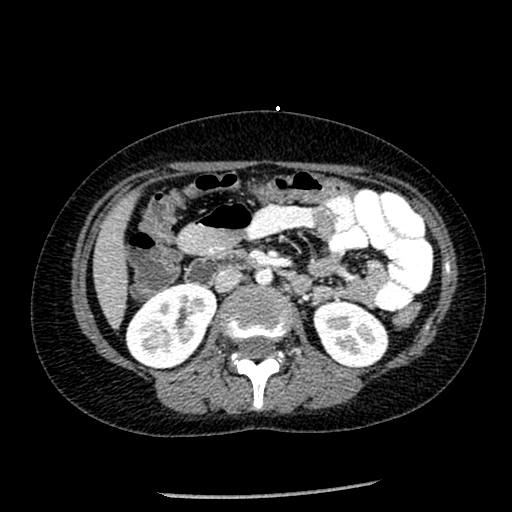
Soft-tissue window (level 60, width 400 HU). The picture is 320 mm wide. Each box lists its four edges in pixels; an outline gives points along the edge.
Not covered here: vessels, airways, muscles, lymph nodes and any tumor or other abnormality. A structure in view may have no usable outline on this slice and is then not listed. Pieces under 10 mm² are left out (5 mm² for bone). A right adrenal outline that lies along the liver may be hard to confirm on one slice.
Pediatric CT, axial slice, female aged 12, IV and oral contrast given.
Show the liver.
Outline (140, 187) (143, 189) (129, 217) (122, 240) (127, 272) (127, 296) (121, 323) (116, 331) (106, 318) (96, 292) (95, 247) (100, 227) (111, 208) (122, 196).
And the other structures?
Vertebral canal: left=236, top=334, right=278, bottom=361
Duodenum: outline (234, 253) (245, 254) (260, 264) (273, 266) (284, 270) (291, 270) (294, 275) (291, 278) (284, 279) (270, 268) (248, 270) (224, 267) (218, 271) (211, 286) (184, 281) (183, 275) (185, 271) (196, 258)
Small bowel: outline (362, 188) (380, 193) (387, 191) (404, 198) (425, 219) (425, 236) (433, 247) (432, 272) (425, 290) (394, 311) (377, 310) (342, 298) (326, 299) (313, 307) (311, 289) (299, 296) (288, 282) (298, 273) (303, 273) (312, 258) (323, 258) (328, 252) (326, 242) (309, 229) (294, 227) (278, 231) (242, 243) (222, 254) (185, 252) (175, 242) (185, 224) (225, 202) (243, 202) (255, 213) (272, 204) (314, 206) (333, 195) (353, 196)
Large bowel: outline (227, 172) (237, 174) (240, 179) (238, 188) (204, 193) (174, 213) (177, 222) (171, 231) (171, 242) (182, 261) (177, 277) (138, 307) (130, 307) (129, 283) (134, 274) (126, 259) (125, 241) (138, 227) (140, 214) (150, 196) (157, 191) (164, 192) (183, 186) (200, 174) (220, 175); outline (297, 170) (309, 170) (339, 178) (352, 184) (355, 187) (355, 191) (352, 194) (341, 192) (328, 195) (318, 202) (270, 203) (265, 207) (248, 191) (250, 184) (264, 182) (276, 173) (287, 174); outline (416, 300) (419, 300) (422, 303) (422, 306) (414, 321) (406, 328) (395, 325) (392, 322) (393, 316)
Right kidney: outline (180, 284) (196, 284) (209, 289) (217, 300) (216, 311) (201, 341) (186, 360) (164, 369) (146, 366) (137, 361) (127, 348) (125, 337) (128, 324) (150, 298)
Left kidney: outline (332, 301) (355, 304) (382, 324) (387, 334) (387, 348) (376, 363) (364, 367) (347, 367) (329, 356) (320, 340) (312, 317) (316, 308) (325, 302)
Bone: left=228, top=295, right=292, bottom=337; outline (233, 354) (237, 354) (235, 358) (238, 361) (241, 359) (248, 359) (256, 365) (272, 357) (279, 365) (278, 370) (270, 374) (266, 380) (263, 389) (262, 404) (259, 408) (257, 408) (253, 404) (254, 393) (251, 380) (247, 375) (238, 372) (237, 366) (232, 359)
Body surface (skin): outline (246, 110) (308, 114) (373, 134) (425, 167) (446, 188) (468, 218) (479, 242) (485, 268) (486, 293) (481, 328) (460, 370) (418, 409) (351, 431) (292, 433) (253, 429) (197, 437) (156, 437) (113, 427) (84, 413) (55, 387) (46, 374) (32, 337) (31, 290) (44, 241) (70, 196) (108, 158) (147, 135) (188, 120)